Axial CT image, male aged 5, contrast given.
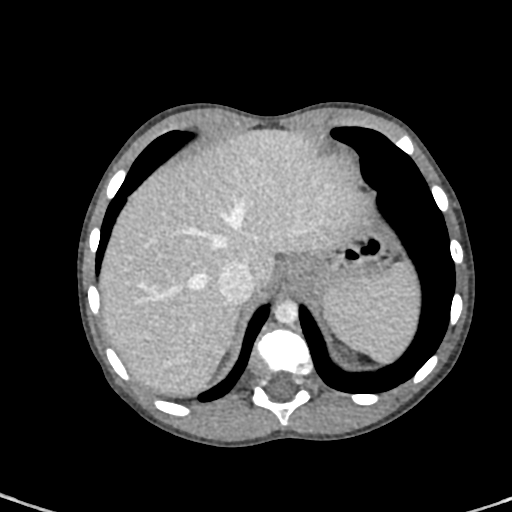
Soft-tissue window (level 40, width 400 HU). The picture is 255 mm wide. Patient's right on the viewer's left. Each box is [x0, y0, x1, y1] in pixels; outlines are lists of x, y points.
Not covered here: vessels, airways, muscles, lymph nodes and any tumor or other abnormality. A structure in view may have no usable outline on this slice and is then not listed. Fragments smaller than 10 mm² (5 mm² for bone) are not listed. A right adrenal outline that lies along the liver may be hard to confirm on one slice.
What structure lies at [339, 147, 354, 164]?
Heart.
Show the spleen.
Outline 399,262 408,265 414,275 417,317 406,347 393,361 384,364 350,347 333,332 324,317 323,296 344,277 369,278.
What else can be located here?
Vertebral canal: [268, 373, 295, 398]
Right lung: outline 173,131 187,132 191,136 125,197 125,202 111,226 99,264 97,261 97,252 100,243 100,231 110,203 124,183 135,160 146,147 157,138; outline 263,306 267,307 267,316 253,340 251,350 247,358 247,362 240,375 227,392 208,401 201,400 199,398 201,394 217,386 223,380 225,380 232,371 240,357 240,353 242,351 242,344 244,342 244,337 248,325 255,313
Left lung: outline 336,128 374,130 413,161 443,217 455,274 449,318 437,348 408,379 372,393 343,391 331,387 320,376 302,328 301,307 315,323 327,357 336,368 346,374 375,374 397,362 414,341 422,315 422,282 402,238 378,204 378,190 362,174 360,154 333,135
Esophagus: [286, 259, 315, 287]
Liver: outline 254,131 298,132 332,153 341,165 352,167 357,188 369,201 371,225 324,249 297,254 277,251 273,255 271,277 261,288 255,286 252,270 245,261 237,259 228,263 217,275 215,285 225,298 238,303 239,314 211,376 199,389 188,394 146,387 126,369 104,321 100,277 117,218 132,195 156,173 234,136
Stomach: outline 367,230 379,230 391,240 395,250 391,264 370,276 362,277 353,274 341,276 324,290 317,291 314,288 317,281 317,269 311,256 335,246 358,232
Bone: [88, 286, 99, 313]; [89, 228, 99, 251]; [106, 349, 128, 379]; [107, 170, 124, 198]; [155, 401, 188, 415]; outline 257,387 259,387 264,392 271,402 277,404 291,402 296,395 302,390 304,390 309,397 305,402 297,406 288,415 286,423 283,424 270,409 257,405 254,402 253,396 255,389; [258, 330, 310, 373]; [352, 394, 377, 405]; [396, 136, 413, 153]; [414, 356, 437, 382]; [432, 186, 447, 210]; [450, 240, 462, 262]; [451, 294, 462, 323]
Body surface (skin): outline 325,102 369,106 402,122 424,146 453,191 463,217 473,266 473,307 459,354 446,375 415,405 384,425 359,435 325,440 279,439 225,447 199,443 165,431 137,413 112,388 90,347 82,324 78,298 78,253 86,215 97,187 128,140 145,123 168,109 186,104 219,104 271,115